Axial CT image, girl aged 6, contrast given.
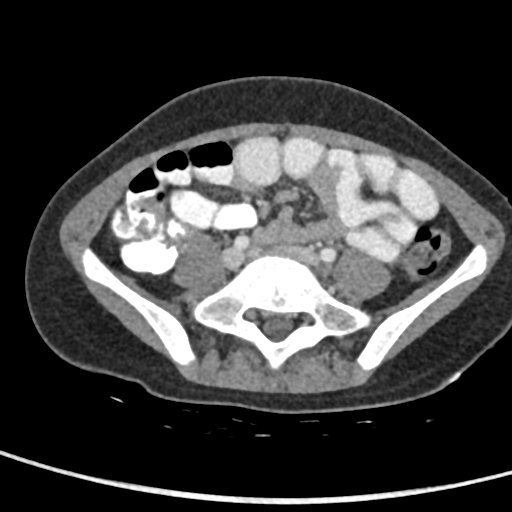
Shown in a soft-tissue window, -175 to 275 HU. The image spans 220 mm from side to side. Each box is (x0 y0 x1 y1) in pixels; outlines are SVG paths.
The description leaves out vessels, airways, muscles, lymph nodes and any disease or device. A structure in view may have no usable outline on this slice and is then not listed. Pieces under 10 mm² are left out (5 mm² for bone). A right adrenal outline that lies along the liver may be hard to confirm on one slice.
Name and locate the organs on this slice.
[{"structure": "small intestine", "location": ["outline M261 135L280 140L302 137L330 148L389 156L430 185L438 199V210L432 218L415 224L413 236L390 263L352 247L341 237L258 245L252 242V227L207 229L178 243L168 241L171 200L155 167L156 159L170 150L202 142L225 140L234 145Z"]},
{"structure": "large intestine", "location": ["outline M147 166L154 169L169 199L164 224L165 241L178 247L174 264L160 274L137 271L125 265L120 259L116 239L110 228L112 214L122 201L128 183Z", "outline M423 222L432 225L444 224L450 233V247L446 256L431 275L425 279L413 281L407 276L402 264V252L414 238L417 226Z"]},
{"structure": "bones", "location": ["outline M87 249L125 286L169 313L179 322L187 336L189 347L194 356L192 360L186 364L176 361L146 318L132 304L108 286L91 279L86 274L82 257Z", "outline M272 256L289 258L305 266L331 297L366 315L369 319L367 324L341 335H325L313 345L295 351L275 368L252 341L220 331L196 318L194 311L198 304L225 287L254 260Z with a hole M249 307L280 312L306 311L316 323L298 328L283 341L272 342L253 323L241 317Z", "outline M478 245L486 253V264L483 271L455 285L431 302L398 336L379 363L369 369H364L358 362V358L377 328L391 315L408 308L440 286Z"]},
{"structure": "skin surface", "location": ["outline M266 75L316 78L367 93L417 123L510 196L511 329L510 340L499 351L478 361L445 388L422 399L360 412L283 416L167 401L125 381L76 367L47 345L28 308L25 267L35 227L58 189L97 154L173 98L214 82Z"]}]